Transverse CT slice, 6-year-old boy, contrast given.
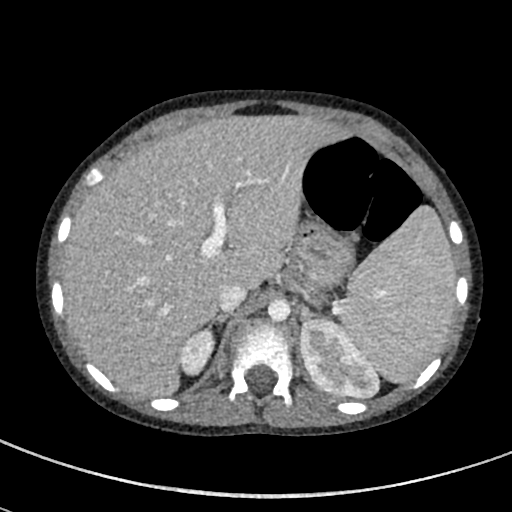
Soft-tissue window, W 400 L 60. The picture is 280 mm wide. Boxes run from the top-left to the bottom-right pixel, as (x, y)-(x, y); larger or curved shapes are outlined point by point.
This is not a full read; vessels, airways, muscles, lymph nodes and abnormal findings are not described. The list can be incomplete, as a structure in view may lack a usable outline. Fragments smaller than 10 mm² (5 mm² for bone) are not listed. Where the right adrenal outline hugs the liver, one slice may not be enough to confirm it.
Outlined structures:
[{"structure": "liver", "location": ["outline (244, 116) (312, 118) (343, 126) (350, 133) (320, 143) (303, 160) (297, 177) (298, 216) (283, 266) (252, 289) (237, 308) (232, 311) (220, 309) (185, 340) (176, 356) (178, 386) (172, 393) (148, 397) (128, 391) (94, 363) (68, 315) (63, 272) (66, 245) (74, 220) (100, 181) (136, 152) (181, 130)"], "area": "area 138.3 cm²"},
{"structure": "right kidney", "location": ["outline (201, 330) (209, 331) (213, 336) (213, 346) (211, 353) (205, 365) (200, 371) (197, 373) (187, 373) (181, 367) (178, 361) (178, 354) (182, 346) (192, 336)"], "area": "area 3.3 cm²"},
{"structure": "right adrenal", "location": ["(209, 314)-(227, 329)"]},
{"structure": "vertebral canal", "location": ["outline (259, 365) (269, 368) (275, 376) (275, 381) (273, 385) (265, 391) (255, 390) (249, 384) (246, 378) (248, 372)"]},
{"structure": "stomach", "location": ["outline (306, 218) (315, 220) (338, 238) (351, 243) (355, 250) (355, 263) (349, 275) (340, 287) (328, 293) (317, 293) (304, 287) (292, 280) (285, 271) (290, 244) (299, 225)"], "area": "area 11.3 cm²"},
{"structure": "left adrenal", "location": ["(299, 306)-(317, 321)"]},
{"structure": "large bowel", "location": ["outline (346, 136) (361, 136) (367, 140) (380, 159) (388, 158) (399, 165) (422, 194) (421, 202) (379, 243) (368, 241) (360, 226) (353, 231) (342, 232) (325, 224) (311, 210) (301, 190) (301, 170) (309, 154) (326, 142)"], "area": "area 26.6 cm²"},
{"structure": "left kidney", "location": ["outline (315, 318) (323, 318) (338, 324) (377, 374) (378, 388) (374, 395) (371, 397) (336, 395) (312, 379) (302, 359) (301, 334) (302, 323)"], "area": "area 12.6 cm²"},
{"structure": "spleen", "location": ["outline (424, 204) (433, 209) (447, 238) (454, 274) (454, 306) (447, 331) (431, 358) (413, 377) (395, 383) (385, 378) (362, 353) (343, 328) (341, 319) (351, 275)"], "area": "area 40.9 cm²"},
{"structure": "bone", "location": ["(52, 284)-(63, 311)", "(58, 218)-(69, 240)", "(88, 365)-(113, 390)", "(90, 170)-(101, 182)", "(152, 399)-(176, 410)", "outline (265, 330) (271, 330) (281, 339) (286, 347) (286, 354) (291, 371) (287, 384) (289, 402) (286, 402) (281, 395) (274, 392) (278, 381) (278, 374) (264, 362) (257, 362) (244, 371) (243, 377) (247, 387) (245, 391) (237, 393) (233, 397) (230, 395) (234, 386) (232, 373) (240, 357) (241, 349) (247, 344) (250, 336)", "(339, 402)-(364, 413)", "(416, 360)-(439, 385)", "(450, 223)-(461, 242)", "(456, 279)-(467, 302)"]},
{"structure": "body surface (skin)", "location": ["outline (228, 89) (323, 92) (375, 106) (394, 117) (417, 138) (459, 192) (475, 226) (481, 252) (483, 294) (480, 316) (469, 351) (457, 371) (434, 397) (418, 409) (376, 427) (339, 435) (179, 435) (138, 425) (110, 413) (73, 381) (57, 358) (38, 311) (35, 269) (41, 231) (61, 187) (91, 151) (140, 112) (177, 96)"]}]